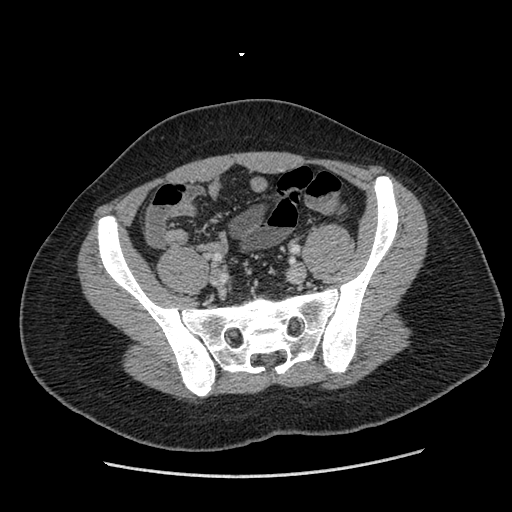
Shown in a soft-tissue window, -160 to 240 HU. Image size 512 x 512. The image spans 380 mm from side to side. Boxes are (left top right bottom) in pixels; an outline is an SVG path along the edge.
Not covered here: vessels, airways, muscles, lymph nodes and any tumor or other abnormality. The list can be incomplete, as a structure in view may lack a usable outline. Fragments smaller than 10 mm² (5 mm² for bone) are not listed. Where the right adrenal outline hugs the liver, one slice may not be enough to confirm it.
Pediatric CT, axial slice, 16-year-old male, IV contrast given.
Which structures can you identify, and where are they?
Small bowel: outline M214 178L218 181L216 200L210 196L207 188L208 184Z; outline M256 177H261L265 179L267 182V186L259 192H255L250 184L251 180Z. The large bowel is at outline M168 182L200 184L204 188V194L203 196L198 195L194 199L192 205L194 213L169 217L165 222L164 228L167 231H183L187 235L186 240L174 246L155 247L146 241L143 215L151 193L159 186Z; outline M304 163L311 164L316 172L327 168L340 177L343 190L336 212L327 215L300 203L297 206V227L288 239L265 249H244L242 240L228 233V224L232 218L251 205L262 204L266 210L263 222L278 202V176Z. Bone at outline M381 176H386L392 184L398 220L394 237L367 283L356 324L354 353L343 371H333L324 362V332L320 334L313 354L308 359L293 363L283 373L275 369L287 360V352L283 348L253 353L250 365L263 367L259 372L230 371L218 363L204 340L193 333L212 361L215 374L209 391L200 396L183 381L175 354L160 325L108 273L100 255L98 222L111 216L117 225L123 258L137 284L157 306L176 308L185 327L183 310L238 308L257 300L276 303L334 289L338 301L340 287L357 277L369 259L378 219L375 185Z with a hole M293 315L305 321L304 331L298 338H292L285 332L287 321Z with a hole M228 327H238L244 336V343L237 349L225 347L223 332Z. The body surface (skin) is at outline M256 98L304 106L393 148L420 165L449 193L473 229L501 297L503 316L495 344L478 373L425 406L380 426L336 435H277L222 451H170L130 441L64 406L33 376L24 358L19 329L20 301L26 276L38 250L70 205L143 133L186 110Z.